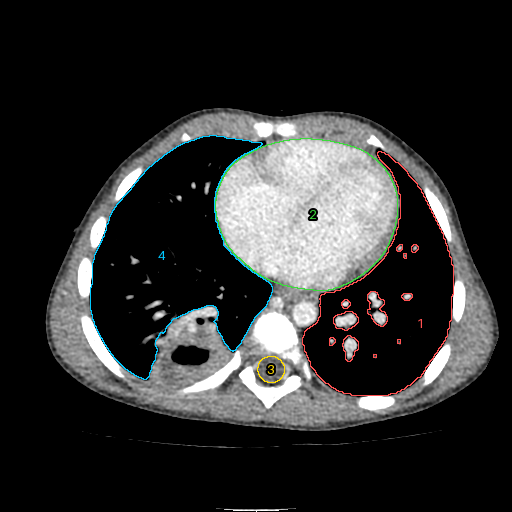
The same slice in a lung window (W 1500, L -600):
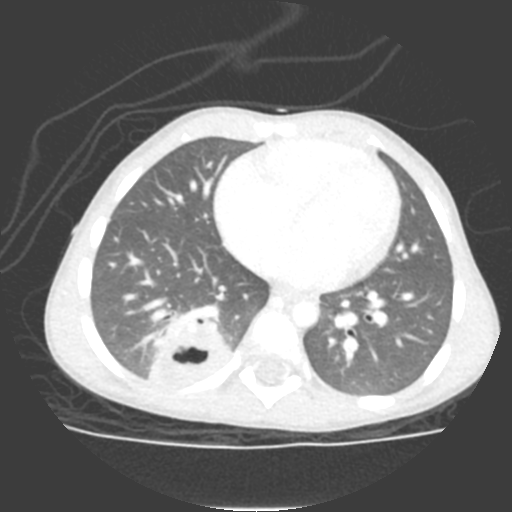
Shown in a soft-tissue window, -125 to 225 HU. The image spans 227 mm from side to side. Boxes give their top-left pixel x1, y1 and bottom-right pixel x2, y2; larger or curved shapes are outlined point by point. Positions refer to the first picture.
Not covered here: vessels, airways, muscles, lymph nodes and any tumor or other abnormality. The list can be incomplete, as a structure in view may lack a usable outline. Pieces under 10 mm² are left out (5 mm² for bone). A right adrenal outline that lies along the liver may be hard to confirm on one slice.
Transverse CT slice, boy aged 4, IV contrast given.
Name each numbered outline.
1: left lung
2: heart
3: spinal canal
4: right lung
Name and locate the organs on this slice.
| Organ or tissue | Where |
|---|---|
| Spinal canal | x1=257 y1=356 x2=284 y2=382 |
| Right lung | outline [209, 135, 262, 143, 226, 169, 215, 192, 214, 211, 223, 244, 245, 266, 268, 281, 272, 292, 266, 306, 254, 318, 233, 351, 224, 343, 213, 321, 218, 314, 214, 306, 207, 305, 174, 318, 156, 339, 155, 360, 149, 376, 143, 379, 125, 369, 113, 357, 94, 325, 90, 310, 94, 254, 112, 210, 144, 171, 176, 146] |
| Left lung | outline [378, 151, 398, 162, 417, 183, 443, 233, 453, 265, 451, 320, 445, 340, 421, 376, 410, 385, 388, 395, 351, 395, 336, 390, 316, 374, 304, 351, 302, 337, 320, 315, 320, 295, 362, 278, 384, 257, 394, 238, 400, 217, 400, 195, 392, 173, 379, 159] with a hole [371, 291, 384, 301, 379, 309, 387, 320, 382, 326, 367, 312, 370, 308, 367, 295] with a hole [346, 311, 354, 313, 358, 321, 346, 330, 337, 328, 333, 318] with a hole [348, 335, 358, 342, 358, 348, 349, 361, 342, 345] |
| Heart | outline [300, 138, 330, 140, 367, 152, 385, 168, 397, 195, 395, 227, 383, 254, 363, 274, 333, 289, 291, 287, 256, 273, 228, 247, 216, 217, 217, 190, 234, 162, 267, 144] |
| Esophagus | x1=288 y1=291 x2=317 y2=301 |
| Skeleton | x1=77 y1=258 x2=91 y2=296; outline [83, 316, 87, 316, 92, 322, 105, 348, 118, 365, 122, 376, 117, 375, 109, 369, 96, 355, 90, 346, 82, 328, 81, 319]; x1=90 y1=217 x2=105 y2=247; x1=116 y1=168 x2=141 y2=199; outline [237, 351, 239, 352, 240, 356, 240, 363, 235, 369, 229, 373, 222, 382, 213, 388, 192, 392, 183, 391, 185, 388, 192, 386, 195, 383, 200, 382, 213, 375, 226, 365, 233, 358]; outline [249, 366, 252, 368, 255, 382, 259, 386, 268, 388, 279, 387, 284, 383, 287, 378, 293, 375, 299, 377, 300, 385, 294, 390, 277, 399, 268, 408, 242, 381, 239, 376, 240, 373]; x1=254 y1=124 x2=273 y2=136; x1=254 y1=312 x2=299 y2=363; x1=276 y1=126 x2=295 y2=136; x1=359 y1=396 x2=394 y2=410; x1=367 y1=135 x2=382 y2=147; x1=424 y1=345 x2=450 y2=383; outline [426, 188, 436, 197, 441, 205, 449, 228, 449, 240, 440, 226, 428, 201, 425, 191]; x1=453 y1=281 x2=465 y2=321 |
| Outer skin contour | outline [216, 108, 270, 115, 324, 111, 355, 114, 391, 132, 427, 163, 451, 199, 465, 244, 495, 312, 495, 342, 474, 380, 441, 402, 414, 413, 338, 430, 293, 431, 185, 419, 141, 409, 86, 387, 62, 367, 48, 342, 46, 312, 54, 280, 79, 223, 110, 176, 138, 148, 180, 118] |